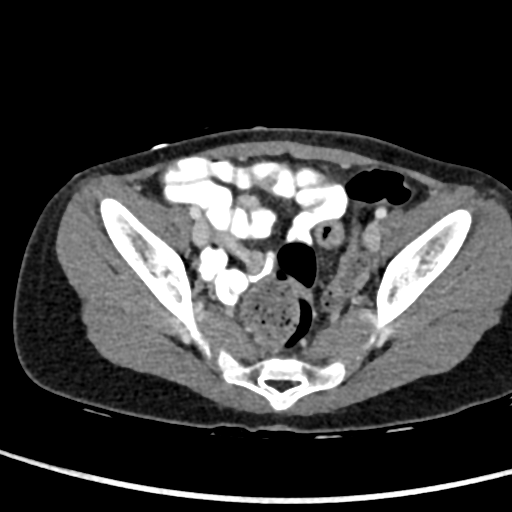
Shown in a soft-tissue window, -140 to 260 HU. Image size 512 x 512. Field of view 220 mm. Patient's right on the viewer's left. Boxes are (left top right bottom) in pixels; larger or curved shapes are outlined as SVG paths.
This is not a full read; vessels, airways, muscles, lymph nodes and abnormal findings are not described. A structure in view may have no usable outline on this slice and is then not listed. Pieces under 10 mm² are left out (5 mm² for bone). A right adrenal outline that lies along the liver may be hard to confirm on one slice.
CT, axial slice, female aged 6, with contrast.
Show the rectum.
Outline M264 278L276 282H294L311 296L314 303L315 317L309 333L301 343L286 352H275L262 345L250 332L242 317L241 306L246 293L256 282Z.
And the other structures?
- Small bowel: outline M205 156L222 157L239 167L257 161H285L293 169L308 166L337 180L346 196L341 215L318 221L310 228V243L286 238L294 218L303 211L295 200L258 185L251 186L248 190L275 213L276 219L267 237L243 238L240 241L246 248L261 253L272 250L273 259L270 272L250 281L234 305L221 302L214 285L203 281L198 271L200 253L214 233L212 224L198 206L168 203L163 194L161 175L170 162L184 157Z
- Large bowel: (274 241 318 290); (314 219 345 249); outline M373 166L401 172L412 195L410 200L400 207L378 203L359 208L357 218L362 226L358 244L368 255L369 275L362 288L351 296L341 309L327 312L322 308L320 297L347 249L353 215L352 202L347 195L345 184L355 172Z
- Bone: outline M106 198L119 202L182 261L191 293L193 317L200 334L196 340L185 324L177 320L156 297L114 245L101 213V203Z; outline M222 351L243 368L253 369L266 360L277 358L294 359L320 370L339 362L343 365L344 373L342 379L334 386L303 395L284 409H275L263 395L243 385L229 383L225 379L224 371L218 362Z with a hole M267 379L296 380L300 385L280 392L273 386L266 385L264 382Z; outline M456 210L467 211L471 219L459 249L441 272L401 313L385 325L382 324L377 315V293L389 263L407 245Z
- Body surface (skin): outline M249 126L321 128L362 134L479 170L510 185V400L480 405L399 430H365L319 437L281 432L216 431L131 417L59 396L29 377L14 344V296L29 237L55 193L79 172L96 164L165 142Z